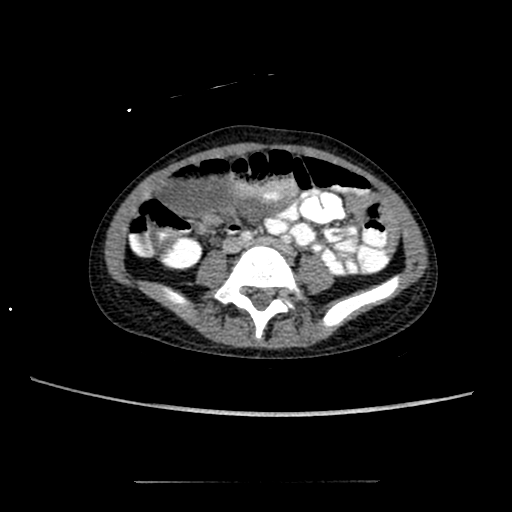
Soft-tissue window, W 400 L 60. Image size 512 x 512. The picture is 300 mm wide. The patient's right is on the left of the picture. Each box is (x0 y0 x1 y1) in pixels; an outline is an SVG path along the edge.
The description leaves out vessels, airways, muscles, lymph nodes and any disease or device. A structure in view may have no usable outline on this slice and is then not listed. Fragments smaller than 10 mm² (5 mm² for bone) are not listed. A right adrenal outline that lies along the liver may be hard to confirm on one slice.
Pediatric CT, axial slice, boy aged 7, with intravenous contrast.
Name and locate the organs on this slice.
| Organ or tissue | Where |
|---|---|
| Small bowel | outline M234 205L238 211V215L235 219L221 223L214 231L207 235H200L193 230L196 221L200 217L209 214H214L228 206Z; outline M297 153L333 162L365 176L388 200L400 232L395 251L382 269L370 274L332 275L318 256L299 250L290 234H269L265 231V217L285 207L301 192L293 174Z |
| Large bowel | outline M265 148L292 151L291 174L299 187L292 199L272 209L262 199L248 197V200L259 201L266 208L255 226L243 217L240 202L200 215L185 235L201 244L202 254L197 262L186 268H171L158 259L138 256L131 250L127 231L133 214L171 172L196 160L227 158Z; (224 222 242 233) |
| Bone | (166 290 184 303); outline M255 245H261L279 253L290 269L297 289V291L285 286L243 285L240 287L239 292L248 298L259 311H263L276 299L292 306H289L286 311L277 312L271 316L258 338L254 320L246 309L231 301L224 303L215 296L229 278L242 255L250 246Z; outline M395 277L397 278V285L389 295L360 306L349 313L336 324H325L324 317L334 305L351 297L372 290Z |
| Body surface (skin) | outline M234 125L303 130L330 136L364 155L400 187L427 228L437 263V280L431 301L411 325L390 338L353 351L310 359L269 361L234 359L172 347L130 333L102 312L90 287L88 263L94 235L110 205L139 174L171 150L213 130Z |